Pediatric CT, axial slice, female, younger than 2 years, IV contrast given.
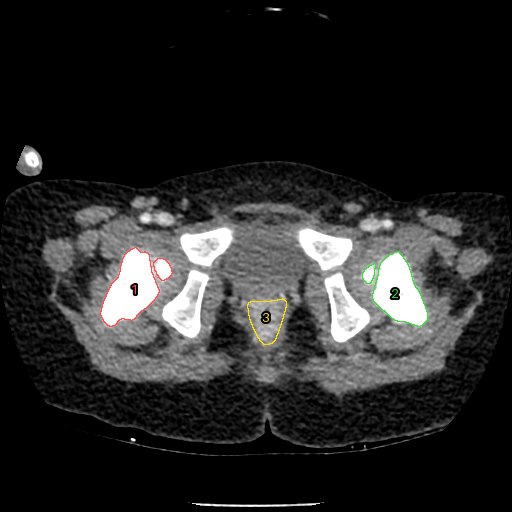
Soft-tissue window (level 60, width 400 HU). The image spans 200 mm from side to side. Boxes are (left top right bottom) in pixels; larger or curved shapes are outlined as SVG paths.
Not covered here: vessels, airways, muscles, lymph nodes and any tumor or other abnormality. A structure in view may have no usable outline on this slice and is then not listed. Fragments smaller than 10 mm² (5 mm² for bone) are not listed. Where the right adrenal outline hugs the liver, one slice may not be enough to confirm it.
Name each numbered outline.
1: head of the right femur
2: head of the left femur
3: rectum
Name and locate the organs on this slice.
[{"structure": "head of the right femur", "location": ["outline M134 247L149 254L151 271L159 292L155 299L134 319L122 318L115 325L109 326L100 315L102 303L111 283L118 276L124 254Z", "(153 258 172 280)"]},
{"structure": "bladder", "location": ["outline M252 229L272 230L284 234L300 249L304 259L303 269L297 284L289 292L273 298H251L236 293L231 287L226 271L228 250L240 232Z"]},
{"structure": "rectum", "location": ["outline M282 298L286 301V307L276 338L272 343L263 344L257 337L250 322L247 304L250 301H270Z"]},
{"structure": "head of the left femur", "location": ["(362 263 375 283)", "outline M396 251H399L407 262L413 282L427 311V320L420 326L394 320L372 299L380 262Z"]},
{"structure": "remaining bones", "location": ["outline M191 270H196L206 274L208 279L201 299L199 331L195 336L188 337L179 332L165 320L162 316V311L164 306L176 297L183 289Z", "outline M223 227L231 231L232 238L224 251L218 255L210 265L206 266L194 263L188 258L180 243V238L184 234H197Z", "outline M306 228L329 236L349 239L351 241L352 248L343 262L339 265L323 270L319 263L309 256L300 244L298 238L299 232L300 230Z", "outline M337 273L341 274L346 291L355 302L368 313L370 318L358 332L345 341H336L332 336L331 305L324 282L326 278Z"]},
{"structure": "body surface (skin)", "location": ["outline M30 161L57 177L139 186L233 164L288 161L341 174L397 197L448 191L493 194L510 207L507 213L511 272L506 302L510 306L485 367L463 404L442 427L420 437L319 449L272 438L235 445L198 444L115 427L66 411L43 395L26 367L1 307L4 302L0 271L4 213L1 205Z"]}]